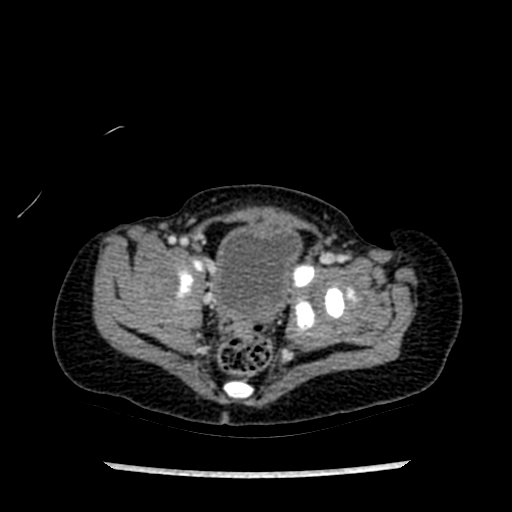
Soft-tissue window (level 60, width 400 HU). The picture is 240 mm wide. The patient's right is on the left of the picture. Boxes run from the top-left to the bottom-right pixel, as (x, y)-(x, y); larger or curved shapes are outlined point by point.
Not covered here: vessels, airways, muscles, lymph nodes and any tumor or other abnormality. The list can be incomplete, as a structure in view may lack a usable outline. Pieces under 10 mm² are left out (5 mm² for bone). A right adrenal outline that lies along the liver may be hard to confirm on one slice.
Axial CT image, boy, 2 years old, IV contrast given.
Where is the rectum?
Outline (224, 316) (231, 316) (242, 320) (251, 331) (271, 342) (273, 347) (271, 360) (259, 372) (250, 375) (235, 375) (225, 372) (219, 366) (217, 359) (219, 347) (218, 327) (220, 320); 5.5 cm².
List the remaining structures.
- Urinary bladder: outline (255, 224) (282, 226) (295, 231) (300, 237) (301, 248) (289, 273) (282, 305) (267, 315) (248, 318) (220, 309) (212, 299) (211, 285) (218, 250) (225, 237) (238, 228); 14.5 cm²
- Large intestine: (252, 320)-(266, 332)
- Left femoral head: outline (333, 287) (336, 287) (342, 291) (344, 291) (347, 287) (350, 287) (354, 292) (354, 303) (352, 305) (347, 301) (345, 303) (342, 314) (337, 318) (332, 317) (327, 312) (325, 307) (325, 294) (328, 289); 1.5 cm²
- Other bones: (180, 274)-(191, 292); (195, 262)-(201, 269); (224, 382)-(252, 397); (294, 266)-(314, 286); (296, 302)-(314, 327)
- Skin surface: outline (235, 184) (274, 185) (313, 195) (337, 208) (361, 234) (373, 241) (385, 240) (398, 230) (412, 229) (427, 235) (443, 249) (459, 281) (462, 316) (447, 360) (427, 388) (399, 401) (312, 421) (277, 426) (226, 427) (155, 413) (115, 397) (88, 391) (66, 375) (54, 351) (52, 322) (60, 287) (81, 246) (103, 230) (166, 214) (199, 192)